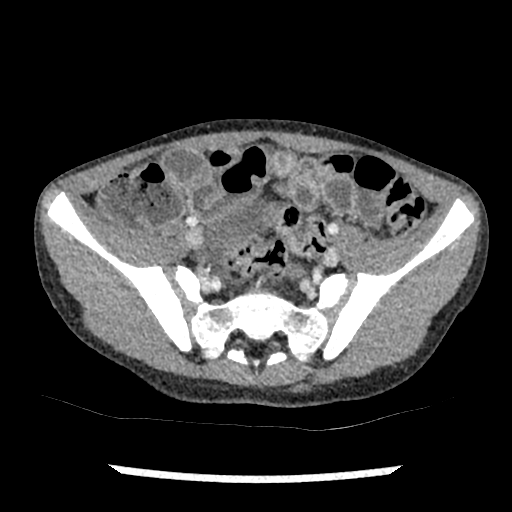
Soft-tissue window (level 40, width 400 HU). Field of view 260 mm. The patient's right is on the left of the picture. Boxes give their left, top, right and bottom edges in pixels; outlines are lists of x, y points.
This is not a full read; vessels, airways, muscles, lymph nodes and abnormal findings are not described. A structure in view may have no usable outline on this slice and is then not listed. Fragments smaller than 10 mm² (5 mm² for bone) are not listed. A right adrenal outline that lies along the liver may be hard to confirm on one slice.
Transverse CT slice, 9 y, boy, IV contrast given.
On this slice:
The small intestine is at outline (257, 143) (289, 150) (298, 157) (335, 152) (353, 155) (350, 178) (380, 201) (381, 220) (371, 226) (355, 215) (337, 215) (324, 201) (311, 211) (303, 209) (275, 190) (274, 184) (278, 179) (274, 175) (257, 195) (204, 222) (190, 211) (186, 191) (172, 180) (161, 161) (164, 152) (171, 148) (191, 148) (207, 153) (219, 148); 28.3 cm². The large intestine is at outline (150, 161) (161, 164) (169, 181) (183, 198) (185, 209) (177, 219) (161, 227) (147, 231) (132, 231) (108, 219) (97, 207) (95, 197) (99, 188) (111, 177); outline (271, 201) (291, 204) (305, 216) (321, 216) (329, 243) (327, 251) (318, 258) (302, 257) (289, 251) (288, 259) (301, 264) (307, 272) (296, 279) (284, 277) (277, 284) (269, 281) (268, 270) (264, 266) (258, 268) (253, 278) (245, 279) (237, 271) (225, 269) (221, 262) (222, 254) (245, 238) (256, 234) (268, 239) (275, 234) (266, 224) (268, 204); outline (364, 153) (375, 154) (392, 165) (425, 199) (427, 207) (423, 220) (405, 235) (396, 237) (392, 234) (385, 221) (383, 201) (354, 181) (354, 165) (358, 157); 33.2 cm². Urinary bladder: outline (254, 198) (262, 198) (265, 202) (265, 215) (261, 225) (247, 236) (225, 248) (216, 257) (211, 257) (203, 248) (203, 235) (207, 226) (220, 216); 5.4 cm². Bones: outline (61, 192) (65, 194) (91, 236) (108, 253) (131, 266) (159, 266) (162, 269) (180, 302) (189, 332) (191, 347) (188, 350) (180, 349) (170, 338) (137, 288) (126, 276) (96, 251) (63, 229) (47, 214) (49, 205); outline (178, 266) (187, 268) (199, 280) (200, 302) (211, 306) (221, 306) (240, 296) (268, 294) (307, 310) (317, 306) (320, 285) (326, 278) (343, 274) (347, 285) (336, 303) (317, 310) (326, 319) (327, 332) (319, 345) (305, 355) (305, 359) (292, 352) (288, 335) (281, 329) (269, 336) (255, 338) (239, 327) (229, 332) (223, 349) (213, 357) (206, 354) (208, 348) (202, 347) (192, 332) (191, 320) (201, 303) (186, 297) (175, 278); left=227, top=350, right=246, bottom=363; left=267, top=352, right=286, bottom=364; outline (457, 199) (463, 202) (473, 215) (473, 221) (453, 241) (414, 266) (391, 285) (376, 302) (347, 345) (336, 356) (326, 359) (324, 349) (339, 313) (357, 283) (357, 275) (359, 273) (387, 275) (402, 268) (434, 236). The skin surface is at outline (222, 119) (295, 120) (342, 130) (443, 170) (465, 182) (477, 194) (485, 210) (488, 228) (487, 257) (481, 281) (429, 359) (404, 382) (373, 397) (303, 408) (190, 403) (160, 393) (97, 353) (80, 340) (59, 316) (40, 280) (34, 250) (35, 209) (45, 187) (64, 172) (101, 156) (180, 128).